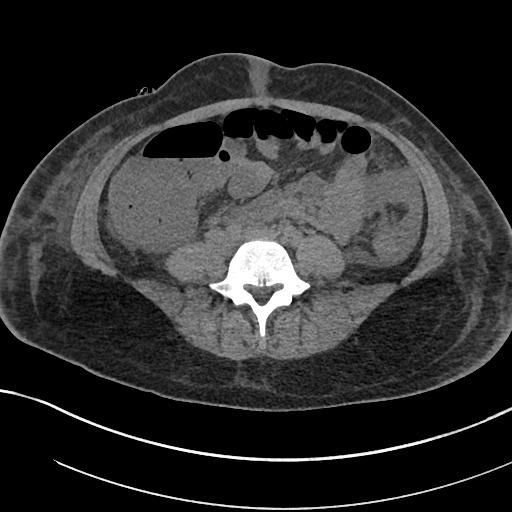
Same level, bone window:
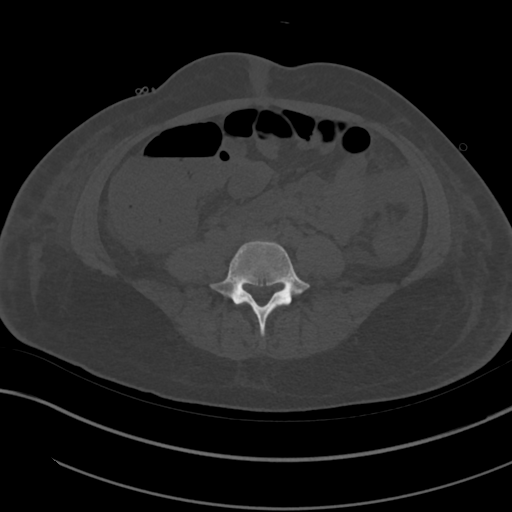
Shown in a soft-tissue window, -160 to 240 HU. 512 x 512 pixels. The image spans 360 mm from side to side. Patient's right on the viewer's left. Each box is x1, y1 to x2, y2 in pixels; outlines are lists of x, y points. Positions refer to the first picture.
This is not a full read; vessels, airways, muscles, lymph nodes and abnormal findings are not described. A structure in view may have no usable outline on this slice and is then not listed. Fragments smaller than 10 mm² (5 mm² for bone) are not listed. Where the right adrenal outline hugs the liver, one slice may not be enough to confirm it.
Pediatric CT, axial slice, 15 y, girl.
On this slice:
| Structure | Location |
|---|---|
| Large bowel | outline [198, 120, 216, 121, 224, 138, 199, 181, 195, 200, 198, 231, 185, 243, 163, 253, 146, 254, 128, 249, 117, 239, 110, 224, 108, 187, 111, 178, 157, 132]; x1=372 y1=233 x2=396 y2=258 |
| Small bowel | outline [262, 106, 348, 120, 371, 131, 374, 144, 368, 155, 364, 178, 363, 220, 345, 243, 292, 216, 279, 217, 265, 226, 245, 223, 231, 209, 256, 198, 256, 195, 238, 199, 224, 188, 202, 191, 205, 171, 225, 141, 223, 117, 237, 108] with a hole [250, 141, 269, 159, 277, 157, 286, 141, 291, 141, 299, 150, 317, 149, 322, 155, 330, 154, 339, 145, 346, 159, 331, 182, 311, 171, 294, 182, 261, 194, 273, 170, 263, 160, 247, 158] |
| Bone | outline [257, 240, 274, 242, 281, 246, 295, 274, 309, 285, 300, 293, 293, 294, 287, 305, 279, 305, 268, 314, 263, 335, 260, 333, 257, 316, 248, 303, 235, 304, 229, 296, 211, 286, 222, 282, 227, 277, 230, 263, 240, 247] with a hole [264, 280, 267, 286, 281, 283, 283, 287, 261, 306, 243, 287, 246, 284, 262, 286] |
| Body surface (skin) | outline [225, 52, 250, 54, 282, 66, 325, 62, 358, 70, 400, 94, 463, 155, 511, 225, 511, 333, 486, 363, 442, 387, 407, 397, 305, 411, 251, 411, 175, 401, 103, 379, 25, 343, 1, 324, 1, 225, 38, 163, 63, 138, 105, 108, 131, 96, 147, 96, 191, 62] |